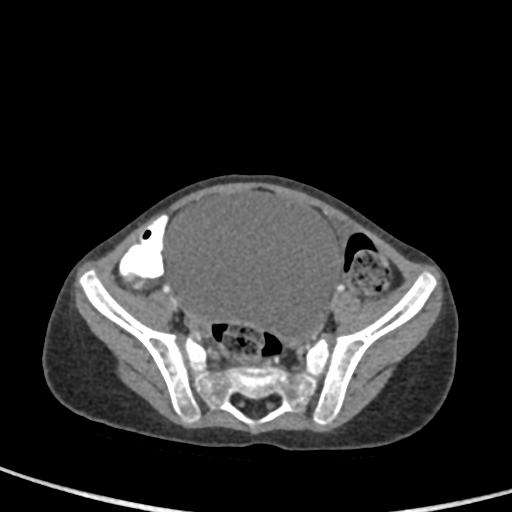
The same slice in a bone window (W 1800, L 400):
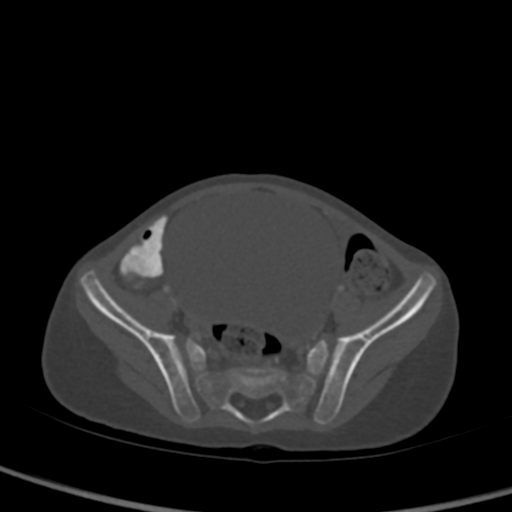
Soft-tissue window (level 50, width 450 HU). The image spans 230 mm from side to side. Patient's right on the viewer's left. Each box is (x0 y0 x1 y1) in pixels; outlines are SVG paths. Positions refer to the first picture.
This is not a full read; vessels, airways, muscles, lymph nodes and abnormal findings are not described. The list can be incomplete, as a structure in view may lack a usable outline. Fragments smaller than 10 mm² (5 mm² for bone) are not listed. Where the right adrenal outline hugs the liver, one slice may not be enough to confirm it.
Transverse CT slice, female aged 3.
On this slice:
Small intestine: (118 213 168 291). Urinary bladder at outline M238 190L272 192L303 202L327 220L339 242V270L327 307L315 329L297 342L286 343L270 329L244 321L192 317L180 305L168 281L164 240L171 220L199 200Z. Large intestine at outline M214 322H239L272 332L283 344L284 354L278 361L264 364L239 363L227 359L220 354L212 340L209 325Z; outline M355 230L368 234L381 248L390 264L392 281L390 286L381 293L361 294L349 288L344 281L341 272L344 244L348 235Z. Bones: outline M90 271L109 295L133 318L152 330L171 334L174 337L186 371L191 396L199 409L200 414L197 419L186 421L175 409L162 373L142 342L103 314L90 301L81 284V278Z; outline M425 273L434 278L435 284L424 303L410 318L366 348L349 379L337 413L327 421L320 423L315 416L331 362L329 356L311 399L301 411H285L266 419L281 405L277 393L252 397L234 391L228 401L247 419L245 421L225 409L208 404L199 393L186 350L188 340L203 349L204 367L210 373L247 367L297 374L307 368L308 352L317 343L325 342L330 356L340 337L358 332L386 314Z. Skin surface at outline M231 174L275 175L315 187L419 250L442 271L457 313L456 363L451 386L442 405L418 431L388 445L349 451L295 452L261 446L201 447L155 439L91 421L71 411L53 394L43 369L44 339L57 296L77 262L171 193L207 178Z.